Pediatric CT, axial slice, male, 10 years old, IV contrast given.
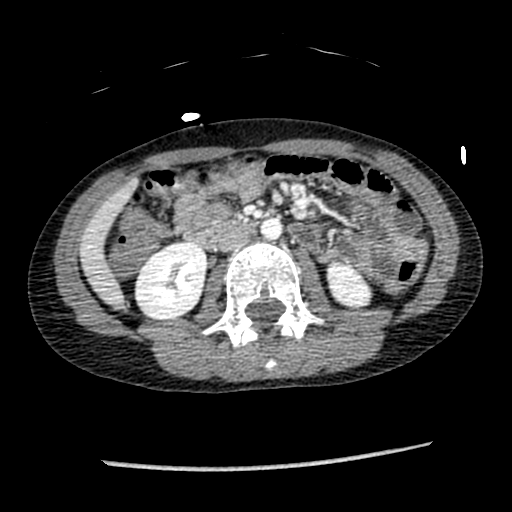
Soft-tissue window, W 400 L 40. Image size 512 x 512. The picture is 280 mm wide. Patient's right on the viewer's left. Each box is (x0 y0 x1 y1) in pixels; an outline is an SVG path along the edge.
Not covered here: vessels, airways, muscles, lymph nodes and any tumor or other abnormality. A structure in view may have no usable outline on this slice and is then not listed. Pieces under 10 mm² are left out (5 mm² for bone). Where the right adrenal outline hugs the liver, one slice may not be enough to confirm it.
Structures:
[{"structure": "liver", "location": ["outline M131 180H135L132 191L103 241L104 258L124 301L122 309H115L106 304L92 288L82 269L78 250L84 229L96 211L116 190Z"], "area": "9.1 cm²"},
{"structure": "small intestine", "location": ["outline M277 153L339 157L369 165L388 176L401 196L419 212L423 220L422 231L414 240H405L397 246L388 272L379 285L371 284L352 263L338 258L321 262L290 238L287 226L294 221L318 224L329 244L356 223L338 195L304 182L279 179L248 203H241L230 192L220 195L219 199L233 209L243 224L217 238L219 251L209 252L197 241L179 238L174 233L172 204L179 191L192 182L261 163Z"], "area": "45.1 cm²"},
{"structure": "large intestine", "location": ["outline M159 167L198 173L169 199V215L159 246L144 258L133 274L121 279L114 273L109 262L111 244L143 176L149 170Z", "(384 242 425 295)"], "area": "18.2 cm²"},
{"structure": "right kidney", "location": ["outline M177 242H193L200 246L205 254L206 269L200 296L195 305L180 316L167 319L151 318L136 302L137 276L155 252Z"], "area": "13.1 cm²"},
{"structure": "left kidney", "location": ["(327 261 371 308)"], "area": "4.6 cm²"},
{"structure": "bones", "location": ["outline M257 243L288 251L298 268L301 300L306 309L321 321L307 323L300 337L286 333L279 323L286 305L278 298L266 296L261 300H252L243 310L251 321L249 327L256 333V337L244 344L240 342L234 345L223 329L204 332L217 323L226 310L225 276L231 259Z"]},
{"structure": "skin surface", "location": ["outline M244 118H294L335 124L391 142L432 168L464 205L476 227L483 251L479 292L462 321L442 341L401 367L367 379L327 386L227 393L160 391L100 377L61 357L37 328L28 298V271L34 247L61 200L100 164L183 124Z"]}]